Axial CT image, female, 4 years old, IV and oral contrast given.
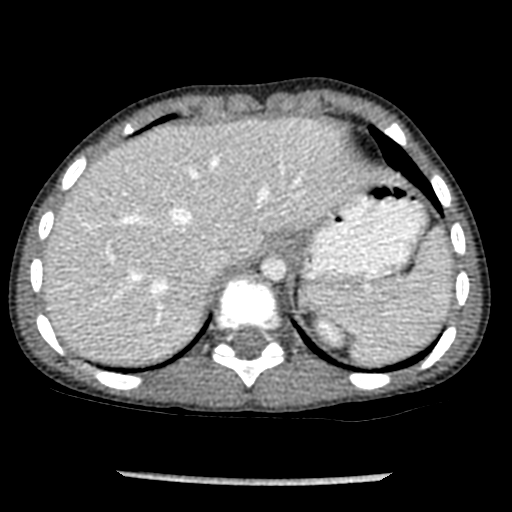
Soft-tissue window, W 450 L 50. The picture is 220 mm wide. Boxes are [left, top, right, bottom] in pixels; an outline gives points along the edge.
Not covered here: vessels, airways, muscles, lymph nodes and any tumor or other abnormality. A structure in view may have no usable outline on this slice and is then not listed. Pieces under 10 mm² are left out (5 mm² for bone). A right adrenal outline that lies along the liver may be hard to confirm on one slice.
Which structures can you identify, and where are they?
| Organ or tissue | Where |
|---|---|
| Liver | outline 282,115 313,118 339,128 344,132 356,161 378,168 391,177 370,179 337,202 307,233 270,232 262,238 261,253 225,266 209,287 196,332 167,358 148,365 123,366 93,361 71,351 57,335 48,315 43,276 54,224 66,196 78,179 117,147 160,126 208,125 253,116; 92.5 cm² |
| Spinal canal | [234, 328, 263, 356] |
| Esophagus | [273, 236, 302, 260]; 1.1 cm² |
| Left adrenal gland | [298, 292, 313, 312] |
| Stomach | outline 377,181 408,188 428,208 427,226 409,262 401,270 375,279 305,282 300,274 300,265 314,228 334,206; 17.5 cm² |
| Spleen | outline 435,226 442,230 447,242 451,276 450,302 439,329 422,347 399,361 375,367 354,362 350,358 353,336 320,313 304,288 367,284 400,276 414,265 426,237; 18.9 cm² |
| Left kidney | [314, 317, 343, 349]; 1.2 cm² |
| Left lung | outline 373,127 397,144 411,159 431,186 433,193 437,199 438,205 435,205 415,184 398,169 388,164 378,143 370,131; 2.4 cm² |
| Bones | [30, 259, 42, 291]; [37, 315, 63, 353]; [38, 212, 53, 238]; [62, 158, 85, 189]; [97, 372, 140, 389]; [125, 125, 131, 133]; outline 271,343 276,343 281,348 283,352 281,355 283,360 272,367 261,371 249,386 232,368 220,364 213,357 215,353 214,349 223,344 234,352 234,356 236,358 240,360 251,361 259,358 265,348; [218, 280, 274, 328]; [350, 373, 388, 389]; [384, 123, 405, 144]; outline 451,327 455,330 455,336 449,347 439,359 431,365 423,368 421,366 422,364 432,353 444,332; [431, 175, 451, 206]; [450, 224, 465, 253]; [456, 272, 469, 305] |
| Skin surface | outline 302,77 340,80 389,101 422,133 459,187 479,232 490,288 485,331 467,363 446,380 419,391 287,413 201,413 127,405 75,391 37,369 20,347 12,327 8,301 10,270 28,211 64,158 111,116 149,96 191,85 255,84 |